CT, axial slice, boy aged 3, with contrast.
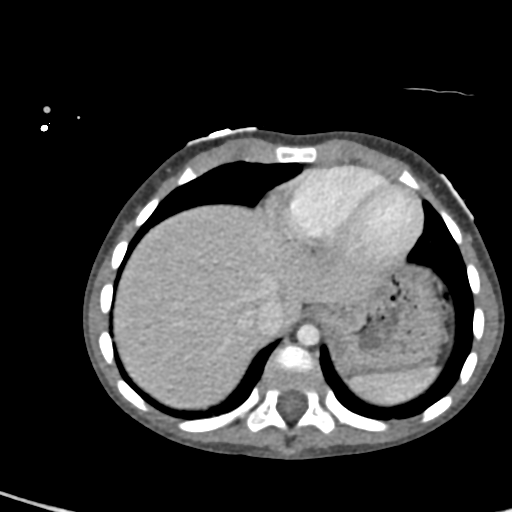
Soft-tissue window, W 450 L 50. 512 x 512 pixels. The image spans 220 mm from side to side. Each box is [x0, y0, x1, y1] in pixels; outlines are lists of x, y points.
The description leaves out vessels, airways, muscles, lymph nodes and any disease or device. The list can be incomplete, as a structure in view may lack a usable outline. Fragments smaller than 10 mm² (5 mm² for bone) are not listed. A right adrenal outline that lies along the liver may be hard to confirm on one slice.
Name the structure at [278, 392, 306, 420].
Vertebral canal.
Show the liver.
Outline 206,206 250,211 288,246 376,277 354,305 304,302 297,320 288,328 284,327 285,313 277,299 262,304 257,310 257,327 262,334 270,333 273,338 252,355 234,386 222,398 209,405 181,407 158,399 130,375 118,350 114,313 126,266 147,234 170,218.
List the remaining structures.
- Right lung: outline 235,162 295,164 297,170 267,189 253,205 229,202 202,203 168,215 152,225 130,249 139,230 171,192 219,166; outline 270,345 272,345 272,349 269,352 261,373 251,388 249,394 238,405 234,407 230,405 226,408 224,407 226,401 242,382 254,359 262,350
- Heart: outline 346,165 371,168 392,184 412,189 421,202 421,232 404,259 388,272 363,271 299,249 277,236 264,220 263,201 275,188 308,172
- Esophagus: [308, 306, 334, 323]
- Left lung: outline 426,203 443,221 465,267 473,305 471,345 453,384 445,394 424,409 403,417 368,417 349,409 336,396 322,370 320,355 323,347 338,378 357,399 375,408 388,409 425,395 442,374 456,343 458,296 450,291 431,266 410,259 413,248 424,232
- Stomach: outline 405,268 422,272 435,291 443,325 443,340 437,360 412,370 376,370 342,376 325,339 326,328 338,319 341,309 357,306 379,276
- Spleen: [348, 366, 441, 405]
- Large bowel: [438, 287, 452, 316]
- Bone: [99, 332, 112, 363]; [100, 284, 112, 312]; [111, 241, 126, 268]; [118, 380, 146, 410]; [136, 199, 157, 225]; [178, 168, 195, 183]; outline 254,389 257,389 258,392 257,401 242,414 237,415 225,424 214,429 201,432 187,431 180,427 180,424 187,421 218,417 232,412 241,406 249,398; outline 270,390 276,390 278,392 275,409 285,426 279,427 270,424 256,431 252,431 247,424 248,418 264,402 266,394; [276, 147, 315, 161]; [277, 346, 311, 369]; outline 307,392 314,392 317,395 318,404 320,408 324,412 326,412 332,419 333,428 329,432 325,433 313,424 298,425 299,421 309,406; outline 328,391 331,391 336,400 348,411 358,416 380,422 385,425 385,428 378,431 367,430 340,421 326,405 326,397; [400, 171, 418, 188]; [423, 396, 451, 421]; [442, 212, 461, 243]; [460, 353, 476, 383]; [468, 265, 479, 293]; [473, 308, 484, 338]
- Body surface (skin): outline 235,128 259,128 290,134 350,131 378,136 422,157 459,194 473,218 495,271 505,309 505,326 485,377 466,403 446,421 414,439 384,449 311,459 270,459 217,453 174,441 130,415 106,390 91,362 83,330 84,295 98,252 125,204 168,158 200,137